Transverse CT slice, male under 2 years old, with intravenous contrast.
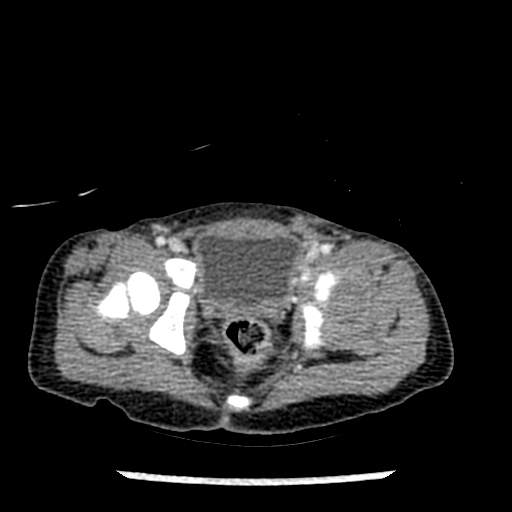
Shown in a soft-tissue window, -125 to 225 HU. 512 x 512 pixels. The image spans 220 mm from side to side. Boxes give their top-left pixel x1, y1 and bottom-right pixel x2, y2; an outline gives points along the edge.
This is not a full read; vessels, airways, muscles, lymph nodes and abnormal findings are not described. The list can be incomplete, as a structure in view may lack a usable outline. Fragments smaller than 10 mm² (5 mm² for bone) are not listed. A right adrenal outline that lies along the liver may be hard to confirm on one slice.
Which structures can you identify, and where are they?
- Right proximal femur: x1=94 y1=272 x2=159 y2=317
- Urinary bladder: outline [204, 231, 252, 236, 279, 232, 298, 239, 303, 252, 290, 291, 290, 306, 256, 305, 241, 313, 233, 313, 224, 307, 198, 301, 198, 265, 193, 245, 196, 236]
- Rectum: x1=221 y1=316 x2=273 y2=378
- Other bones: outline [179, 292, 189, 296, 189, 303, 185, 308, 182, 323, 185, 349, 182, 353, 177, 354, 162, 347, 151, 339, 149, 334, 152, 326, 167, 309, 172, 295]; x1=165 y1=259 x2=194 y2=287; x1=228 y1=396 x2=248 y2=407; x1=303 y1=305 x2=322 y2=346; x1=315 y1=273 x2=335 y2=300
- Skin surface: outline [219, 202, 290, 206, 379, 236, 403, 248, 425, 272, 443, 308, 453, 348, 447, 376, 436, 386, 385, 411, 279, 436, 170, 431, 139, 423, 106, 405, 78, 406, 46, 394, 30, 373, 28, 349, 38, 284, 57, 248, 83, 232, 117, 228]